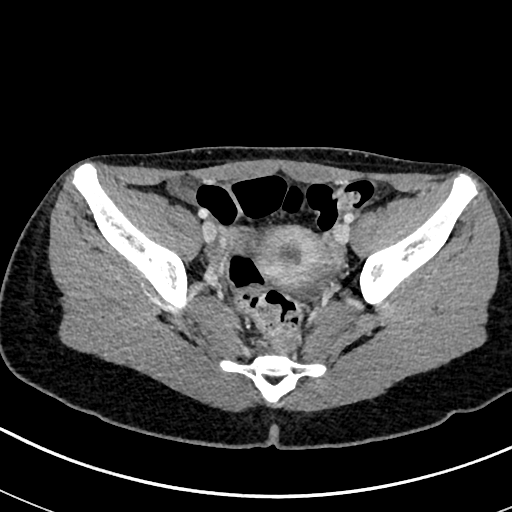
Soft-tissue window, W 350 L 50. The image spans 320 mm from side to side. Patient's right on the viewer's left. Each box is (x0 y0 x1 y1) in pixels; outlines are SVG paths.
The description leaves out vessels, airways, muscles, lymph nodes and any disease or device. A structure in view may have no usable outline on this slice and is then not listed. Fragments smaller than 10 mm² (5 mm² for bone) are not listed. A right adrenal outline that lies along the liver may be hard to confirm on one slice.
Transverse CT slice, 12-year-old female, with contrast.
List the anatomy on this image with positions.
The large intestine is at outline M271 174L281 175L300 186L314 182L338 186L350 180L370 179L375 185V194L365 205L341 214L333 227L324 232L318 229L314 214L305 203L293 214L279 209L256 220L239 216L230 226H225L195 202L196 190L201 184H218Z; outline M234 254L249 256L271 284L298 300L303 306L304 314L300 325L301 346L295 351L285 355L273 354L253 320L236 309L225 276L226 263Z. The gonads (ovaries) are at (204 244 222 260); (327 242 346 264). Uterus and cervix at outline M286 225L298 226L315 234L322 241L327 255V264L321 275L309 285L298 289H289L274 283L262 272L257 262V247L262 236L274 228Z. The skeleton is at outline M84 164H90L95 169L98 183L105 194L134 227L181 260L186 275V300L183 306L179 308L165 300L144 274L104 237L89 204L73 182L75 171Z; outline M260 356H284L292 362L304 366L320 364L325 370L318 376L306 374L300 376L292 389L280 396L276 401H269L264 397L249 376L238 371H226L220 365L223 361H230L239 365L244 364L249 366Z with a hole M262 373L276 375L286 373L287 376L277 385L273 386L261 376Z; outline M461 174L472 181L477 193L456 218L442 246L380 302H368L360 287V275L368 257L401 241L425 223L447 199L454 180Z. Outer skin contour at outline M207 146L347 148L405 160L456 164L479 176L511 215L510 394L475 411L456 415L423 433L392 441L347 449L289 452L257 447L221 451L133 433L68 407L21 381L0 356L1 275L22 230L54 182L72 165L92 156L146 154Z.